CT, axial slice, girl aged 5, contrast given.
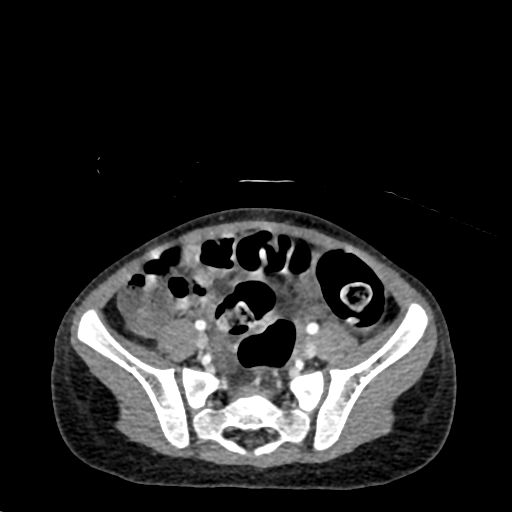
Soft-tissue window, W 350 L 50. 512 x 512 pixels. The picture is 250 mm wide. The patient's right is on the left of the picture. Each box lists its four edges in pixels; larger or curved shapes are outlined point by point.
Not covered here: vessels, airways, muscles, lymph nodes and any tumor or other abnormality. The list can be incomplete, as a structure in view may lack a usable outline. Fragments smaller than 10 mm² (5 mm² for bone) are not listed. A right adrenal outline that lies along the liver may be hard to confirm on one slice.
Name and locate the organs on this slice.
- Small intestine: left=185, top=234, right=234, bottom=278; left=286, top=274, right=318, bottom=297
- Large intestine: outline (173, 244) (184, 245) (181, 273) (185, 276) (204, 276) (210, 282) (214, 296) (205, 303) (193, 304) (177, 312) (157, 336) (142, 337) (127, 326) (117, 306) (117, 295) (125, 280) (139, 265); outline (253, 277) (265, 280) (274, 288) (277, 293) (276, 311) (292, 320) (297, 327) (297, 346) (288, 365) (281, 369) (242, 368) (235, 357) (237, 339) (226, 335) (214, 321) (214, 315) (210, 319) (206, 313) (208, 307) (214, 305) (235, 282); outline (260, 229) (283, 232) (303, 240) (315, 254) (329, 248) (344, 248) (366, 260) (381, 277) (387, 291) (387, 305) (380, 320) (368, 330) (359, 330) (335, 318) (311, 272) (301, 276) (252, 275) (238, 268) (235, 261) (237, 240)
- Bones: outline (90, 310) (95, 312) (110, 336) (129, 354) (153, 368) (173, 369) (173, 378) (185, 414) (186, 445) (178, 447) (166, 437) (155, 408) (138, 379) (78, 337) (82, 316); left=182, top=368, right=218, bottom=408; outline (255, 395) (264, 398) (278, 410) (303, 412) (308, 418) (308, 427) (302, 438) (298, 441) (282, 441) (273, 450) (256, 454) (257, 449) (282, 438) (278, 429) (265, 425) (256, 428) (234, 425) (223, 427) (220, 436) (224, 440) (234, 443) (244, 453) (232, 451) (215, 439) (199, 435) (194, 418) (200, 412) (205, 409) (220, 410) (240, 398); left=290, top=372, right=323, bottom=411; outline (412, 304) (421, 307) (427, 318) (421, 336) (406, 353) (378, 372) (363, 387) (337, 439) (325, 448) (316, 448) (314, 444) (318, 413) (328, 395) (330, 371) (352, 368) (372, 356) (395, 333)
- Skin surface: outline (245, 207) (295, 210) (332, 222) (413, 275) (432, 294) (449, 332) (456, 370) (456, 399) (449, 433) (438, 453) (423, 467) (389, 483) (342, 491) (162, 487) (134, 483) (100, 471) (78, 458) (66, 445) (53, 411) (51, 368) (57, 331) (74, 299) (108, 266) (176, 226) (213, 212)